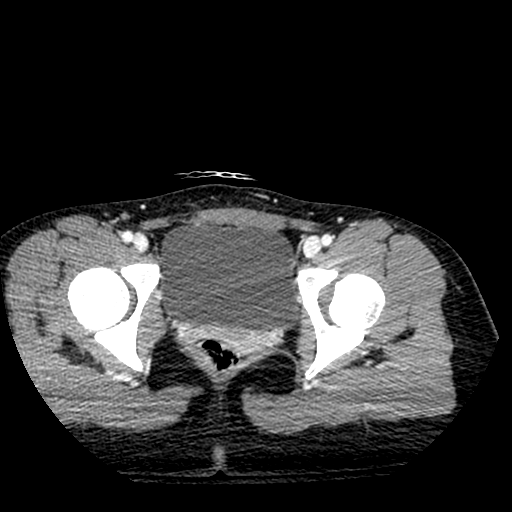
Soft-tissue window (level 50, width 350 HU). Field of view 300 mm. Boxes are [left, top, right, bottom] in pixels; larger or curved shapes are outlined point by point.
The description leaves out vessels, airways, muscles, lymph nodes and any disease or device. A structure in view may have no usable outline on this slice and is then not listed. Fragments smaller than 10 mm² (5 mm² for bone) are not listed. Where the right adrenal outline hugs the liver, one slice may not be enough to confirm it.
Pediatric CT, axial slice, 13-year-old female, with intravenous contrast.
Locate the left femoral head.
At [329, 274, 384, 332].
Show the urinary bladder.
Outline 194,225 262,228 277,232 288,240 294,257 295,298 300,308 299,316 289,330 281,326 257,329 220,320 196,325 168,315 162,303 161,289 163,239 178,226.
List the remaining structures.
Right femoral head: outline 98,266 111,269 123,280 129,291 130,302 120,322 104,330 91,331 81,326 75,319 68,300 68,287 79,272
Rectum: [193, 338, 244, 373]
Other bones: outline 134,263 156,264 160,275 142,308 137,326 136,353 142,363 140,371 121,362 94,338 97,332 107,330 127,320 134,312 138,302 136,289 120,271 124,266; outline 318,267 334,269 338,274 318,292 317,305 325,322 330,326 338,325 353,332 363,331 365,333 360,343 353,349 342,354 307,379 305,373 315,359 317,341 314,327 301,300 297,278 300,270
Skin surface: outline 199,184 255,186 315,203 350,204 381,210 430,230 457,252 485,301 497,330 497,340 470,395 428,445 390,473 376,477 253,484 141,483 96,456 64,426 34,384 10,329 1,289 1,236 18,223 50,210 143,199